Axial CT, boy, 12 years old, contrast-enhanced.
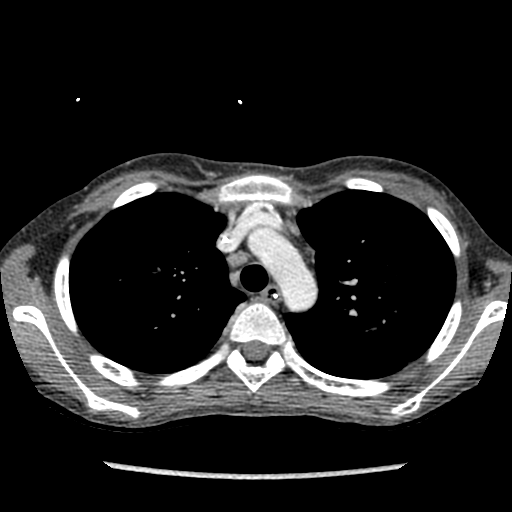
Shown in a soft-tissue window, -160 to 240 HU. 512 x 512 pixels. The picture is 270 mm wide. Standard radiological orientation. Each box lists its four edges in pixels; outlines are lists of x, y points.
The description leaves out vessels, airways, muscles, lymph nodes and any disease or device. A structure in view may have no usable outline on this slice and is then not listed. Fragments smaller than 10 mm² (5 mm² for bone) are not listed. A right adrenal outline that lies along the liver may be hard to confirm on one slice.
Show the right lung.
Outline (153, 194) (185, 196) (208, 206) (225, 219) (213, 246) (225, 261) (229, 284) (244, 294) (244, 299) (234, 307) (219, 336) (202, 357) (182, 369) (162, 373) (134, 369) (98, 350) (80, 328) (70, 298) (70, 265) (82, 239) (117, 208).
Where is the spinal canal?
At left=244, top=341, right=267, bottom=359.
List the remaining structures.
- Left lung: outline (347, 190) (386, 194) (416, 208) (440, 234) (455, 268) (453, 298) (433, 340) (419, 356) (381, 377) (342, 377) (315, 367) (304, 358) (286, 324) (289, 314) (310, 311) (320, 294) (316, 251) (300, 230) (297, 216) (301, 210) with a hole (352, 277) (358, 279) (355, 286) (344, 286) (337, 281) with a hole (350, 307) (357, 310) (357, 317) (347, 314) with a hole (376, 319) (378, 329) (373, 333) (365, 332)
- Thymus: outline (258, 200) (270, 202) (276, 208) (281, 216) (283, 224) (281, 224) (264, 207) (259, 208) (254, 212) (243, 217) (236, 223) (234, 223) (237, 217) (251, 202)
- Esophagus: left=261, top=285, right=281, bottom=303
- Skeleton: outline (24, 305) (33, 306) (42, 313) (56, 349) (75, 376) (91, 392) (96, 396) (110, 402) (135, 408) (138, 412) (137, 415) (134, 417) (118, 409) (95, 409) (91, 407) (88, 403) (86, 395) (58, 359) (55, 354) (56, 353) (43, 332) (35, 324) (26, 321) (18, 321) (14, 318) (14, 309) (18, 306); outline (64, 258) (67, 260) (68, 263) (67, 287) (75, 330) (72, 330) (64, 321) (57, 305) (55, 295) (54, 285) (56, 271) (60, 262); outline (96, 355) (106, 358) (125, 367) (130, 371) (136, 383) (130, 386) (122, 385) (103, 375) (96, 369) (91, 362) (91, 357); outline (147, 182) (155, 185) (155, 189) (152, 192) (136, 197) (121, 205) (114, 206) (115, 201) (126, 190) (138, 184); outline (222, 351) (223, 352) (221, 359) (208, 369) (204, 374) (193, 381) (184, 384) (173, 385) (165, 385) (161, 382) (168, 376) (193, 366) (196, 366); left=220, top=176, right=290, bottom=202; outline (288, 342) (300, 358) (323, 373) (338, 378) (379, 382) (385, 384) (387, 388) (377, 394) (365, 396) (329, 392) (306, 381) (285, 362) (279, 371) (253, 391) (228, 364) (228, 356) (234, 350) (237, 350) (248, 367) (264, 368) (274, 352) (277, 352) (282, 359) (285, 357) (284, 348); left=232, top=304, right=285, bottom=343; left=347, top=178, right=381, bottom=191; outline (493, 301) (502, 301) (506, 303) (502, 318) (500, 320) (489, 323) (479, 331) (473, 338) (469, 347) (458, 362) (440, 380) (425, 392) (421, 397) (416, 409) (401, 414) (393, 413) (393, 408) (405, 403) (409, 399) (426, 389) (444, 372) (468, 341) (486, 306); outline (429, 209) (433, 209) (439, 212) (453, 228) (459, 246) (459, 252) (457, 254) (453, 252) (440, 231) (431, 220) (428, 215); outline (458, 302) (461, 311) (460, 318) (454, 334) (443, 351) (437, 357) (432, 360) (429, 360) (428, 354) (430, 348) (444, 325) (450, 310)
- Outer skin contour: outline (157, 153) (182, 153) (214, 160) (285, 166) (369, 155) (407, 162) (432, 174) (462, 202) (485, 232) (511, 254) (510, 303) (478, 380) (464, 393) (437, 409) (415, 420) (385, 427) (304, 416) (251, 418) (210, 415) (129, 429) (88, 421) (51, 401) (29, 374) (1, 301) (1, 244) (44, 209) (103, 172) (128, 160)